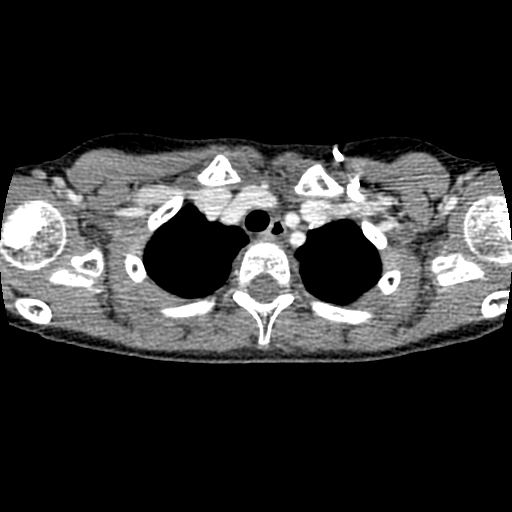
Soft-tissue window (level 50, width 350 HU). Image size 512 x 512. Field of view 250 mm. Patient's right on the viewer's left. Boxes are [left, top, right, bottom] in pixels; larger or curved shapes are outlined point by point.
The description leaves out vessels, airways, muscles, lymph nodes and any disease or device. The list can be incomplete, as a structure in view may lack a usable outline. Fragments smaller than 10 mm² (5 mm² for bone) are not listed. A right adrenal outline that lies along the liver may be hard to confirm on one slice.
Transverse CT slice, female, 7 years old, with intravenous and oral contrast.
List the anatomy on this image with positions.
Spinal canal at [249, 274, 278, 302]. Right lung at outline 187,204 195,206 209,221 238,226 249,236 249,241 234,258 225,283 214,292 197,298 185,298 165,290 148,275 143,262 144,250 155,231. The left lung is at outline 338,220 353,222 374,246 380,262 380,272 375,283 345,303 327,301 308,291 296,256 309,231. Esophagus: outline 274,214 277,214 283,222 286,229 285,236 279,241 254,240 251,235 257,232 264,231 269,226 271,218. Skeleton at outline 34,201 44,202 57,210 65,221 67,233 65,243 58,254 37,269 26,269 14,265 6,258 2,251 7,248 2,240 3,231 5,224 11,221 13,215 25,204; [16, 299, 51, 323]; outline 58,270 66,270 69,273 76,276 84,277 91,280 91,283 87,287 83,285 67,285 51,281 50,279 52,275; [71, 250, 103, 277]; [126, 255, 144, 281]; outline 177,196 181,199 181,205 178,210 168,219 155,228 151,229 148,226 148,220 150,217 166,201; [166, 302, 211, 316]; [199, 155, 239, 186]; outline 239,291 246,293 255,302 259,304 270,304 276,298 283,294 288,294 293,297 292,301 283,308 275,317 271,324 269,339 266,343 261,343 259,341 260,327 257,320 234,299 234,294; [239, 243, 289, 283]; [295, 165, 341, 195]; outline 316,303 327,304 330,306 346,310 362,311 367,314 367,317 363,321 354,323 330,319 317,315 315,313 314,305; [362, 222, 386, 248]; [379, 270, 399, 293]; [432, 255, 454, 272]; outline 459,255 466,261 476,265 483,273 482,276 465,281 460,281 452,285 442,285 438,280 438,275 452,270 457,263; outline 490,196 502,197 510,212 510,261 506,263 490,260 478,254 466,240 464,223 468,210 475,202; [482, 291, 507, 317]. The outer skin contour is at outline 123,132 311,144 404,136 429,142 458,156 483,161 495,171 510,207 510,303 499,324 476,339 389,359 354,363 203,364 159,361 77,347 21,329 10,319 1,302 0,282 1,208 14,176 25,166 55,158 92,138.